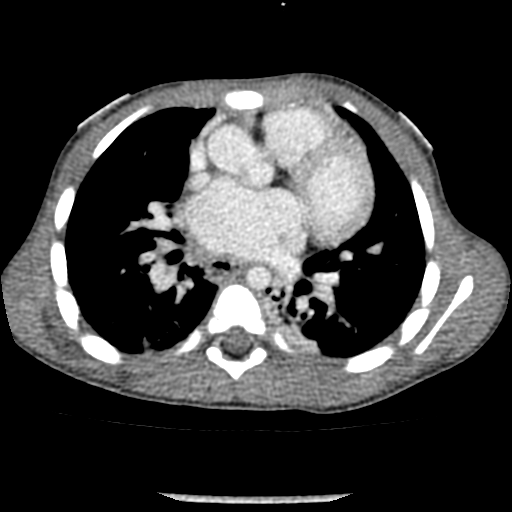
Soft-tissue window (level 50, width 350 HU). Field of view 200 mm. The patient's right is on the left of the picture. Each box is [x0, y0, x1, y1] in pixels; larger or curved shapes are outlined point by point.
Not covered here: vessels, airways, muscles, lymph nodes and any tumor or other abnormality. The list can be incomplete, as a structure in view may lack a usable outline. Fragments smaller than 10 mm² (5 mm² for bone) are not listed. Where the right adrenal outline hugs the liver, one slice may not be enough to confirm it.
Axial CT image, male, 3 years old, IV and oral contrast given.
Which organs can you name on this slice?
Right lung, heart, esophagus, vertebral canal and left lung.
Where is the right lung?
Outline 170,108 204,109 210,115 189,140 187,171 177,197 172,201 151,199 145,207 146,215 131,219 122,232 145,229 164,234 155,235 153,247 140,252 135,259 138,271 148,279 154,296 172,288 175,291 173,303 179,304 195,285 193,272 213,287 213,296 201,319 175,342 160,347 144,336 138,351 128,351 103,336 82,311 68,274 68,223 82,183 112,143 136,122.
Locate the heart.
Outline 301,100 316,100 330,106 363,143 374,184 373,205 364,225 337,245 315,250 285,269 272,269 228,253 195,251 178,231 173,209 187,181 192,145 199,132 213,117 222,113 256,110.
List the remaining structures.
Esophagus: [205, 256, 240, 282]
Vertebral canal: [222, 328, 249, 354]
Left lung: outline 347,115 359,119 373,131 403,176 411,192 423,244 421,280 403,317 381,338 350,355 320,342 306,329 316,314 313,301 325,306 322,318 325,322 334,316 338,324 354,335 363,328 347,319 338,308 336,292 343,286 344,268 341,264 353,262 359,254 381,256 386,243 380,239 361,249 347,244 370,222 377,197 376,174 368,144; [306, 252, 336, 270]
Bone: outline 55,243 61,244 65,255 66,282 61,288 73,297 78,310 75,328 70,327 66,323 60,312 56,299 58,285 54,279 51,268 51,248; [54, 188, 73, 228]; outline 89,335 101,338 108,343 118,354 118,361 115,363 106,362 101,359 98,359 87,352 82,344 81,339; outline 142,108 146,108 146,110 129,123 107,147 95,157 93,154 100,141 123,120; [179, 331, 199, 351]; outline 211,347 216,347 220,351 221,356 225,360 234,362 244,362 257,348 261,348 266,354 259,363 244,370 237,378 234,378 224,368 212,361 208,357 206,352; [208, 285, 265, 333]; [225, 91, 262, 109]; [276, 336, 285, 348]; [346, 104, 356, 111]; outline 380,347 388,347 392,352 390,356 379,365 366,371 359,372 353,372 346,369 349,361 352,358; outline 430,262 433,262 437,266 439,270 439,280 433,297 425,306 428,310 427,317 412,338 404,343 400,343 402,338 402,327 404,322 414,311 424,307 422,304 422,284 426,268; outline 413,181 417,183 424,193 432,215 434,235 433,244 430,248 426,243 422,230 420,217 412,188; outline 466,276 470,276 472,278 471,292 444,320 427,346 420,353 417,353 415,350 416,348 444,314 452,302 462,280
Body surface (skin): outline 297,72 323,73 347,80 402,113 424,135 432,150 445,196 455,214 510,263 507,300 510,307 487,341 465,360 429,379 367,407 337,414 225,411 149,402 82,382 29,354 17,341 1,308 5,304 1,266 28,232 56,161 75,130 108,103 157,85 194,79